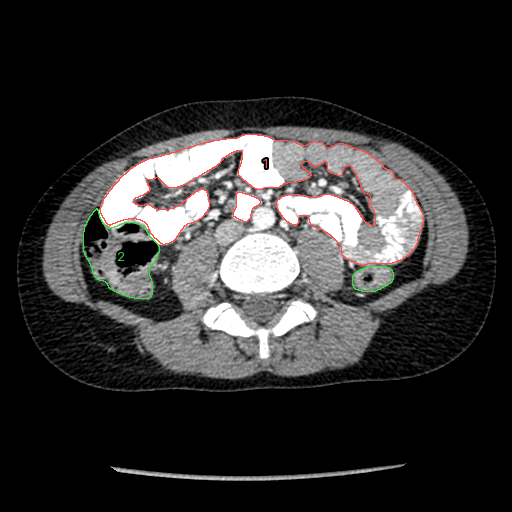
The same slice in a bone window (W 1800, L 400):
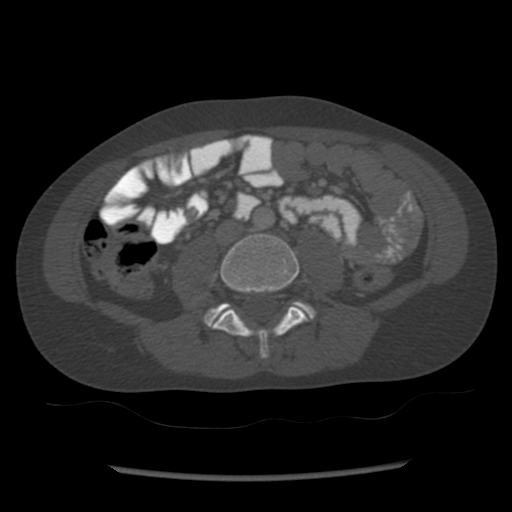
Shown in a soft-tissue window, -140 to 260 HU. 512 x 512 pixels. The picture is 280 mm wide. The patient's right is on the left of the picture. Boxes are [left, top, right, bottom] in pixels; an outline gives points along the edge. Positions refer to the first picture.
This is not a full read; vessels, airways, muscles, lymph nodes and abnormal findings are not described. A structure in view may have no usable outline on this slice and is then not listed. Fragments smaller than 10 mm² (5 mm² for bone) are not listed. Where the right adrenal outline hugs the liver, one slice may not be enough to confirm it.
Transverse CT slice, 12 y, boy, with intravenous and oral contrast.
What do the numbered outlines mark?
1: small intestine
2: large intestine
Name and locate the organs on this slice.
Large intestine at outline 96,208 107,227 135,222 144,226 158,244 159,252 149,268 152,282 150,297 134,298 123,295 94,276 83,251 83,231 89,216; [352, 266, 393, 291]. Small intestine at outline 244,134 264,135 301,145 312,141 322,142 326,147 343,143 373,156 410,188 423,214 414,249 392,263 361,265 345,258 340,245 329,234 312,226 306,215 300,215 296,225 291,224 282,217 275,203 287,194 309,197 331,194 352,203 362,218 372,225 375,214 368,202 370,196 362,191 352,168 347,165 342,174 337,175 327,170 325,161 316,166 304,161 302,166 311,174 308,178 279,187 256,189 238,175 242,158 240,150 177,187 167,187 157,177 146,180 149,191 133,201 158,209 177,206 200,188 207,192 207,211 197,221 185,225 173,241 160,243 139,219 124,219 110,225 105,222 100,213 103,198 136,164 196,144; [232, 191, 260, 221]. The bones are at outline 294,301 308,304 315,311 314,317 295,325 281,335 275,335 270,331 267,335 268,355 264,358 260,356 260,339 255,333 248,336 233,335 221,329 213,329 203,320 204,315 210,308 214,308 221,303 228,303 250,329 254,331 259,329 270,330 279,322; outline 255,233 276,236 296,252 299,271 290,283 280,289 242,292 229,287 220,275 220,266 228,250 236,242. Skin surface: outline 274,96 324,100 397,128 440,152 472,181 491,218 496,254 491,305 472,343 451,362 422,375 308,388 114,391 87,385 56,368 40,352 28,331 16,277 20,236 30,212 44,192 91,150 153,114 191,102.